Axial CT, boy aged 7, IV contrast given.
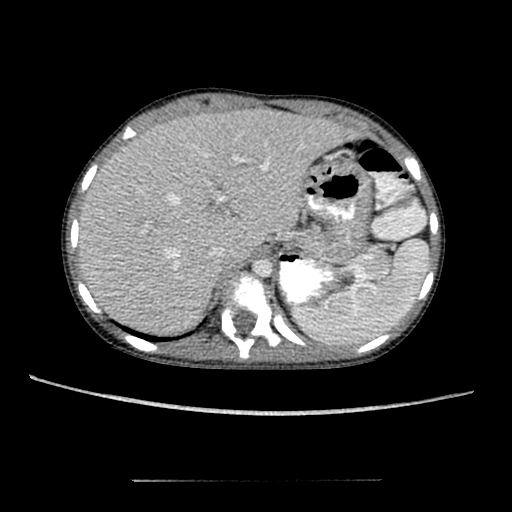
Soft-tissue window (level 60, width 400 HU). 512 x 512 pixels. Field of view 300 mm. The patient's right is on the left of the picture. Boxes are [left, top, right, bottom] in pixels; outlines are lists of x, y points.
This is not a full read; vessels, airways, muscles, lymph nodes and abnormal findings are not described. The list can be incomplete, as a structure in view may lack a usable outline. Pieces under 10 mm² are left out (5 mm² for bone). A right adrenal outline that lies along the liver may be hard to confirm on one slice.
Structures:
Vertebral canal: outline 239,311 249,311 255,316 255,325 246,334 239,332 234,325 234,315. The liver is at outline 248,109 273,110 333,122 364,135 338,143 306,167 301,177 299,209 293,226 269,233 263,244 246,260 224,267 202,317 194,325 173,335 160,335 117,321 93,295 80,258 82,209 98,170 118,149 157,124 192,114. The spleen is at outline 413,238 423,240 429,249 425,275 410,307 390,328 365,341 333,344 310,337 297,324 290,312 292,308 309,306 332,295 383,280 394,266 397,248. Stomach: outline 341,157 354,160 371,180 372,211 365,245 358,254 343,262 346,278 341,288 307,303 288,304 282,300 277,287 278,253 289,251 315,260 323,254 323,229 304,204 306,174 318,162. Pancreas at outline 304,228 318,228 321,232 322,245 321,252 318,257 305,253 296,246 296,240; outline 369,244 373,244 382,249 390,257 391,261 389,269 381,277 370,277 364,266 363,258. The large bowel is at outline 363,137 371,137 384,147 410,177 427,216 426,224 417,233 391,242 374,238 370,234 375,201 372,177 349,155 324,157 340,145. The bone is at [71, 220, 78, 247]; [78, 283, 99, 312]; [82, 165, 96, 190]; [123, 127, 135, 138]; [125, 336, 156, 351]; outline 245,276 257,280 262,285 263,295 271,311 269,327 280,340 277,344 271,345 264,335 253,335 251,333 257,319 257,315 251,310 242,308 233,313 231,312 231,320 235,328 233,335 243,341 248,339 253,340 248,350 248,356 243,358 240,356 240,350 237,344 222,329 222,314 230,306 236,289 235,284; outline 277,315 281,316 284,323 303,342 303,345 289,340 277,329 274,324 274,318; [358, 335, 387, 352]; [405, 158, 420, 179]; [419, 273, 432, 298]; [430, 213, 437, 233]. The body surface (skin) is at outline 202,87 260,94 312,94 345,100 378,115 415,152 441,206 445,249 431,301 414,328 390,351 366,363 325,369 184,367 149,361 116,349 86,322 74,302 62,263 62,219 70,191 95,151 131,115 169,94.